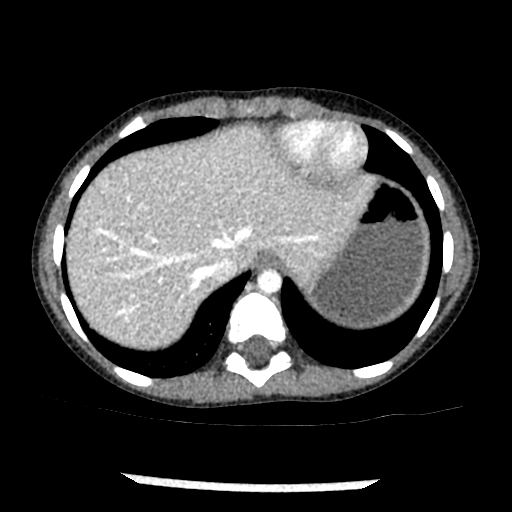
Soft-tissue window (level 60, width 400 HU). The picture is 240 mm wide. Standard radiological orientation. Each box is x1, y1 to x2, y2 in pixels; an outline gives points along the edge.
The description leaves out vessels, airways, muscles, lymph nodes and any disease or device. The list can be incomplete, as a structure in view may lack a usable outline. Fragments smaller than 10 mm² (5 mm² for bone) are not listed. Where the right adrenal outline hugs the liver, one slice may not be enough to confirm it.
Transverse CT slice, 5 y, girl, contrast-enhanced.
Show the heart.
Outline [298, 119, 335, 119, 356, 124, 367, 143, 365, 159, 360, 169, 348, 179, 323, 188, 307, 185, 292, 175, 274, 157, 267, 140, 277, 126].
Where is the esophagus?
At x1=257 y1=250 x2=281 y2=266.
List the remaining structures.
- Spinal canal: outline [253, 336, 260, 336, 269, 343, 270, 353, 265, 359, 253, 361, 248, 359, 243, 354, 242, 346, 244, 342]
- Right lung: outline [196, 117, 207, 118, 214, 121, 215, 124, 202, 133, 155, 143, 128, 151, 108, 161, 89, 180, 88, 179, 95, 164, 115, 144, 127, 136, 139, 130, 143, 130, 159, 120]; outline [245, 274, 247, 278, 231, 302, 225, 327, 215, 350, 205, 362, 186, 373, 156, 377, 127, 369, 109, 359, 88, 334, 89, 330, 115, 346, 141, 354, 169, 350, 186, 336, 205, 301]
- Left lung: outline [364, 126, 388, 136, 409, 156, 425, 180, 441, 224, 441, 271, 431, 304, 409, 341, 383, 361, 348, 368, 323, 363, 299, 345, 282, 312, 284, 280, 290, 280, 307, 305, 328, 323, 345, 330, 370, 330, 395, 321, 412, 307, 426, 283, 431, 255, 430, 228, 424, 210, 411, 191, 394, 179, 366, 168, 369, 144]
- Liver: outline [241, 122, 262, 124, 269, 129, 265, 145, 270, 155, 304, 186, 323, 190, 361, 173, 376, 176, 341, 238, 305, 285, 275, 250, 259, 250, 246, 268, 211, 290, 200, 301, 183, 332, 168, 345, 139, 349, 102, 335, 78, 306, 68, 273, 69, 234, 84, 193, 108, 165, 124, 156, 193, 140]
- Stomach: outline [380, 179, 399, 186, 417, 205, 426, 236, 425, 266, 417, 291, 398, 313, 377, 323, 344, 324, 321, 312, 311, 301, 307, 289, 339, 245, 372, 186]
- Bones: x1=52 y1=225 x2=64 y2=265; outline [62, 294, 64, 294, 68, 299, 86, 340, 75, 331, 69, 322, 62, 306]; x1=69 y1=165 x2=89 y2=197; x1=114 y1=367 x2=151 y2=386; x1=120 y1=117 x2=145 y2=137; outline [234, 352, 242, 357, 245, 361, 246, 366, 253, 371, 265, 369, 270, 364, 270, 360, 272, 357, 280, 352, 284, 352, 288, 355, 290, 365, 285, 369, 272, 374, 261, 386, 258, 387, 241, 374, 230, 371, 227, 368, 228, 365, 226, 363, 226, 359]; outline [250, 293, 260, 293, 274, 304, 284, 329, 284, 337, 282, 340, 271, 340, 261, 334, 255, 333, 243, 341, 233, 342, 230, 340, 230, 318, 232, 312, 235, 305]; x1=354 y1=361 x2=392 y2=378; outline [386, 130, 396, 133, 410, 146, 412, 151, 410, 153, 403, 149, 394, 141, 386, 132]; x1=417 y1=298 x2=439 y2=336; x1=427 y1=176 x2=444 y2=209; x1=443 y1=232 x2=453 y2=271
- Skin surface: outline [275, 87, 320, 88, 359, 97, 405, 123, 434, 150, 457, 183, 477, 235, 478, 269, 469, 296, 451, 326, 422, 356, 387, 382, 353, 397, 326, 402, 279, 401, 196, 409, 167, 405, 132, 393, 83, 361, 60, 336, 40, 301, 32, 273, 32, 244, 44, 203, 73, 156, 129, 109, 154, 98, 181, 92]